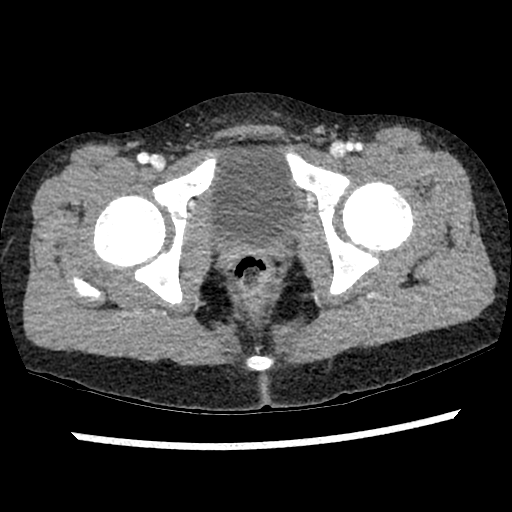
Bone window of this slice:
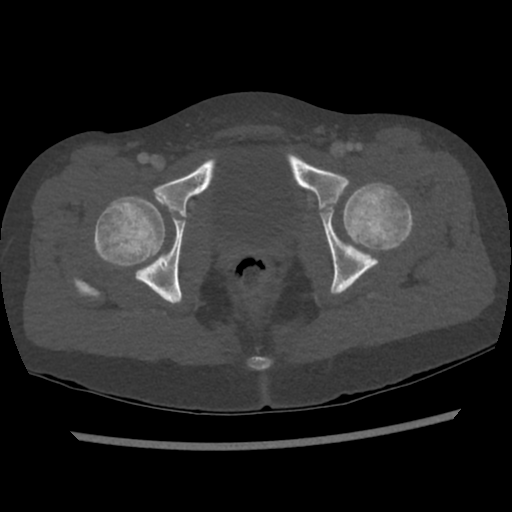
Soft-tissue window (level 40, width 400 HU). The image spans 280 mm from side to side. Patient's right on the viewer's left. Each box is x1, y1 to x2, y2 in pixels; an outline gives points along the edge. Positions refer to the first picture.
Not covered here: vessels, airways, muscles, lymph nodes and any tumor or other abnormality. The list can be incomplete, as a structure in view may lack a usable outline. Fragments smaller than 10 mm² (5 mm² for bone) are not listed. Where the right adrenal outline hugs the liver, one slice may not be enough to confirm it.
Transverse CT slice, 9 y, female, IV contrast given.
Outlined structures:
Right proximal femur: x1=73 y1=276 x2=101 y2=299; outline [124, 196, 134, 196, 150, 202, 159, 212, 164, 224, 164, 238, 160, 248, 149, 259, 135, 265, 108, 263, 96, 253, 94, 247, 94, 230, 100, 214, 112, 201]. Urinary bladder: outline [265, 149, 279, 151, 291, 173, 300, 204, 295, 228, 287, 238, 272, 242, 238, 244, 221, 241, 210, 229, 207, 216, 214, 171, 227, 154]. The rectum is at x1=228 y1=253 x2=275 y2=304. Left proximal femur at outline [371, 182, 383, 182, 400, 192, 412, 215, 413, 227, 407, 239, 398, 247, 388, 251, 375, 251, 356, 244, 344, 226, 343, 213, 348, 199, 359, 187]. Other bones at outline [211, 158, 215, 160, 215, 163, 208, 187, 201, 193, 191, 196, 186, 204, 188, 219, 184, 228, 178, 263, 182, 298, 180, 302, 172, 304, 135, 278, 136, 270, 170, 250, 175, 237, 171, 213, 165, 205, 156, 200, 153, 189, 188, 174]; x1=249 y1=356 x2=271 y2=369; outline [289, 153, 298, 156, 308, 164, 340, 174, 349, 181, 333, 206, 334, 231, 343, 242, 369, 253, 378, 260, 378, 263, 341, 293, 330, 292, 333, 263, 319, 215, 317, 197, 312, 191, 296, 183, 287, 160]. The outer skin contour is at outline [242, 92, 279, 94, 345, 114, 394, 114, 418, 118, 451, 132, 477, 155, 493, 178, 510, 219, 510, 292, 497, 335, 488, 346, 377, 389, 308, 407, 245, 413, 174, 409, 105, 395, 36, 373, 27, 366, 1, 298, 0, 239, 1, 215, 28, 167, 46, 150, 70, 137, 88, 132, 124, 132, 141, 128, 204, 100].